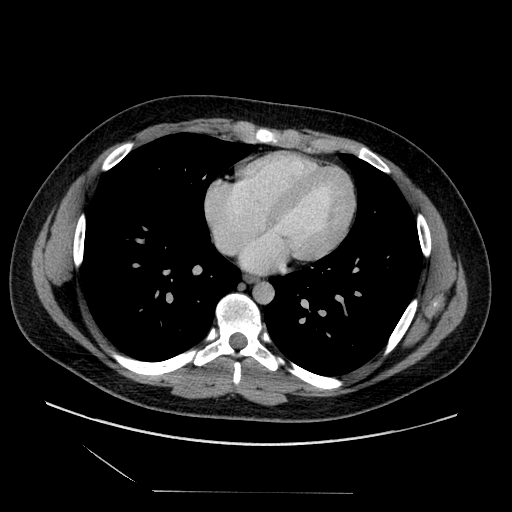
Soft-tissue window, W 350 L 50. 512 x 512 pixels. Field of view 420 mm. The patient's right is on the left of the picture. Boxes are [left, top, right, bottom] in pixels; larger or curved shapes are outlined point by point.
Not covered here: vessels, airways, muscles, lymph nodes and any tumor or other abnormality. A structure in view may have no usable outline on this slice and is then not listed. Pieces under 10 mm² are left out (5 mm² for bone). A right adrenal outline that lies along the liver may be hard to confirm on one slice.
Axial CT, boy aged 15, with intravenous and oral contrast.
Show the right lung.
Outline 182,133 249,144 253,148 220,171 203,196 203,217 209,242 239,270 239,280 218,299 211,324 196,343 166,359 147,361 119,349 104,334 90,311 82,282 86,220 96,189 109,170 141,146 164,136 with a hole 133,237 144,237 146,244 137,244 with a hole 134,261 142,265 133,268 131,264 with a hole 197,263 204,270 193,276 191,269 with a hole 167,268 172,273 164,276 161,271 with a hole 157,289 160,294 155,300 153,295 with a hole 170,290 174,300 168,304 165,293.
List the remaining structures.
- Spinal canal: [228, 332, 247, 349]
- Left lung: outline 344,154 366,162 393,181 415,221 421,268 413,294 381,348 346,373 322,375 295,363 280,350 270,335 264,312 276,295 276,288 270,281 272,278 306,268 312,270 315,262 336,250 350,233 358,214 358,182 350,166 343,161 341,156 with a hole 357,255 360,257 360,270 351,274 with a hole 355,289 362,293 360,298 353,294 with a hole 335,293 344,297 347,317 333,298 with a hole 301,297 310,302 310,314 300,306 with a hole 320,308 328,313 324,318 315,311 with a hole 304,315 306,322 299,324 297,319
- Heart: outline 272,150 295,151 339,167 351,178 355,199 349,228 330,253 291,271 261,275 233,264 217,252 208,229 204,202 210,185 225,170 251,156
- Esophagus: [242, 273, 259, 284]
- Skeleton: [73, 216, 84, 264]; outline 128,143 131,144 131,148 115,164 105,169 103,166 108,156 122,145; outline 192,351 194,352 194,354 191,359 181,366 171,371 155,375 140,374 132,371 122,365 116,358 118,356 128,360 155,363 162,362; outline 231,294 245,296 255,305 260,326 256,338 277,362 277,367 274,370 266,367 252,356 240,353 248,344 248,340 243,333 238,331 232,333 228,338 232,352 220,354 201,365 194,363 198,352 220,338 217,308 219,303; [208, 330, 215, 339]; [233, 362, 240, 382]; [256, 130, 273, 141]; [264, 334, 268, 340]; outline 293,365 298,366 318,376 336,380 339,383 339,385 332,388 320,388 315,386 294,374 291,371 294,369; outline 363,148 375,155 389,170 384,171 360,157 360,151; outline 414,301 416,303 415,311 407,328 397,343 390,350 387,351 392,333 407,308; [418, 214, 430, 254]
- Outer skin contour: outline 183,94 233,96 350,114 396,132 431,157 465,201 489,262 489,311 481,334 465,360 436,383 380,409 328,423 280,425 195,419 142,409 93,387 34,347 16,322 8,285 14,241 30,202 70,149 102,122 137,104